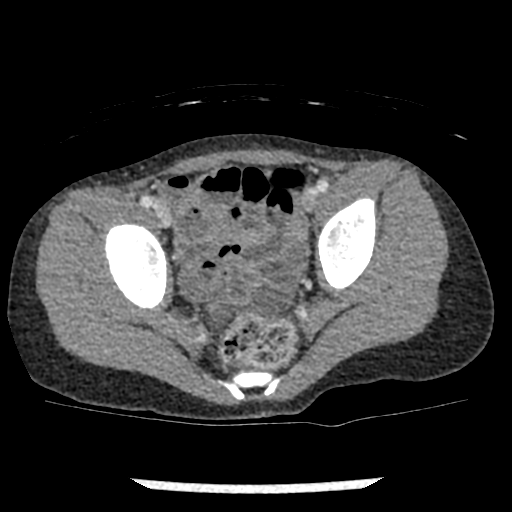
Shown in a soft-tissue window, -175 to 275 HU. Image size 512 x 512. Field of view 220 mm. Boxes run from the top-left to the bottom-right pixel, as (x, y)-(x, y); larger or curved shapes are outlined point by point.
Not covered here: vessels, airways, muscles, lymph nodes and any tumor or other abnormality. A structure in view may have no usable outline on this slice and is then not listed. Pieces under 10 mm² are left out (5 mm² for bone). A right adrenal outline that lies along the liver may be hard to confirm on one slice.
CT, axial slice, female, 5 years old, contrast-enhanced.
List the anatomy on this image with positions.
| Organ or tissue | Where |
|---|---|
| Small intestine | outline (230, 164) (261, 168) (273, 187) (294, 195) (307, 217) (307, 264) (293, 303) (284, 309) (249, 308) (218, 318) (202, 305) (191, 303) (178, 284) (176, 209) (201, 175) with a hole (190, 202) (198, 203) (202, 209) (203, 216) (199, 221) (187, 222) (182, 218) (183, 209) |
| Large intestine | (158, 173)-(192, 201); (184, 205)-(201, 220); (269, 166)-(307, 188) |
| Rectum | outline (246, 311) (285, 316) (295, 322) (297, 345) (295, 354) (286, 367) (278, 370) (236, 369) (227, 366) (221, 360) (220, 339) (237, 316) |
| Skeleton | outline (122, 224) (145, 228) (157, 240) (164, 253) (165, 291) (161, 301) (151, 308) (140, 307) (128, 299) (110, 272) (105, 250) (106, 236) (111, 228); outline (242, 372) (265, 372) (271, 376) (271, 381) (275, 379) (279, 380) (275, 389) (268, 395) (266, 395) (264, 392) (268, 387) (270, 383) (269, 382) (262, 385) (252, 385) (245, 387) (238, 385) (238, 389) (244, 396) (241, 399) (238, 399) (231, 393) (224, 384) (232, 384) (234, 382) (234, 378); outline (362, 198) (369, 198) (374, 204) (375, 234) (372, 254) (363, 271) (349, 285) (335, 288) (329, 284) (323, 272) (318, 250) (319, 236) (326, 223) (334, 215) |
| Outer skin contour | outline (228, 134) (270, 134) (376, 150) (402, 158) (430, 176) (463, 216) (489, 280) (493, 320) (487, 341) (478, 354) (461, 368) (440, 377) (417, 381) (385, 380) (341, 387) (322, 395) (297, 413) (259, 419) (189, 419) (111, 409) (69, 399) (40, 384) (22, 358) (8, 314) (14, 253) (33, 215) (55, 194) (83, 178) (131, 164) (192, 140) |